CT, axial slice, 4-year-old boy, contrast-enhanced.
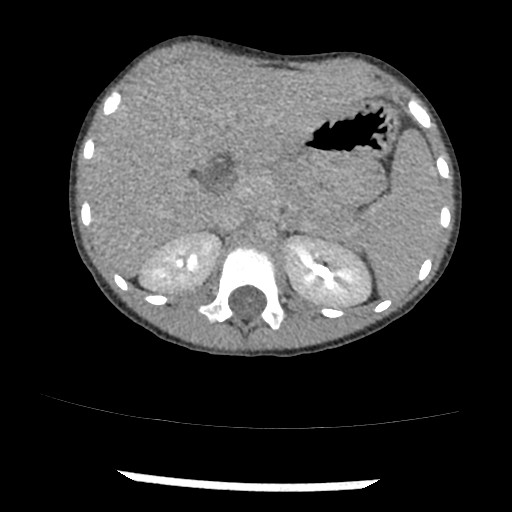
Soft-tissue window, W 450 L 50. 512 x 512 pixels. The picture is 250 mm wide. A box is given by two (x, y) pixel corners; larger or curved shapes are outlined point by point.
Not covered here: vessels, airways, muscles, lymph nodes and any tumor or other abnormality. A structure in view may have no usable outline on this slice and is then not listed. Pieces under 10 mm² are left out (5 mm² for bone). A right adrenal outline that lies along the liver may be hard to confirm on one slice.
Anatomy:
- Liver: outline (179, 62) (295, 72) (358, 73) (375, 78) (384, 91) (326, 113) (298, 139) (289, 152) (288, 160) (283, 163) (258, 172) (242, 172) (237, 169) (235, 159) (226, 152) (221, 151) (205, 159) (196, 171) (198, 184) (215, 196) (234, 191) (245, 208) (243, 223) (234, 229) (201, 229) (169, 239) (146, 256) (134, 275) (126, 276) (109, 266) (93, 246) (88, 195) (90, 174) (100, 137) (119, 108) (122, 94) (145, 77)
- Right kidney: outline (200, 231) (209, 232) (222, 242) (217, 263) (204, 284) (189, 291) (170, 293) (147, 289) (139, 283) (138, 272) (152, 252) (180, 236)
- Gallbladder: outline (219, 154) (225, 154) (233, 160) (237, 178) (232, 187) (227, 191) (222, 193) (213, 193) (207, 190) (199, 182) (198, 171) (206, 161)
- Vertebral canal: outline (245, 285) (249, 285) (258, 289) (265, 296) (266, 300) (264, 308) (257, 315) (249, 319) (244, 319) (233, 312) (229, 304) (230, 294) (237, 288)
- Pancreas: outline (283, 165) (293, 166) (323, 193) (359, 213) (361, 252) (325, 237) (293, 231) (278, 211) (267, 206) (271, 192) (266, 182) (266, 171)
- Left kidney: outline (294, 235) (328, 240) (359, 256) (371, 276) (369, 297) (350, 307) (335, 308) (311, 303) (297, 294) (290, 285) (279, 254) (283, 241)
- Stomach: outline (372, 99) (387, 102) (395, 108) (399, 116) (397, 139) (384, 156) (329, 159) (297, 159) (292, 156) (300, 140) (325, 117) (351, 104)
- Small bowel: outline (359, 158) (379, 159) (388, 180) (380, 197) (361, 207) (352, 207) (330, 196) (307, 179) (292, 163) (293, 161)
- Spleen: outline (410, 129) (423, 136) (435, 168) (439, 190) (437, 234) (412, 287) (400, 295) (382, 295) (377, 290) (376, 277) (361, 237) (371, 218) (390, 198) (394, 156) (402, 134)
- Bone: (81, 203)-(91, 225); (83, 140)-(94, 158); (103, 92)-(120, 114); (114, 275)-(127, 290); (145, 295)-(166, 305); outline (238, 248) (253, 249) (259, 254) (263, 253) (272, 265) (273, 278) (277, 288) (277, 300) (283, 312) (282, 319) (276, 329) (272, 328) (261, 316) (267, 304) (266, 295) (259, 288) (248, 283) (238, 286) (230, 292) (228, 305) (232, 313) (223, 321) (210, 320) (199, 310) (201, 306) (209, 305) (216, 298) (224, 262) (228, 255); (322, 308)-(342, 318); (375, 300)-(390, 312); (408, 100)-(430, 127); (418, 259)-(431, 279); (436, 157)-(448, 177); (440, 207)-(450, 227)
- Body surface (skin): outline (187, 35) (212, 37) (283, 54) (337, 51) (365, 54) (398, 70) (425, 96) (439, 117) (455, 154) (461, 186) (461, 212) (456, 242) (447, 265) (411, 309) (369, 335) (330, 349) (291, 356) (235, 356) (206, 353) (167, 341) (131, 320) (105, 296) (84, 264) (72, 231) (69, 182) (74, 146) (93, 102) (127, 64) (162, 41)